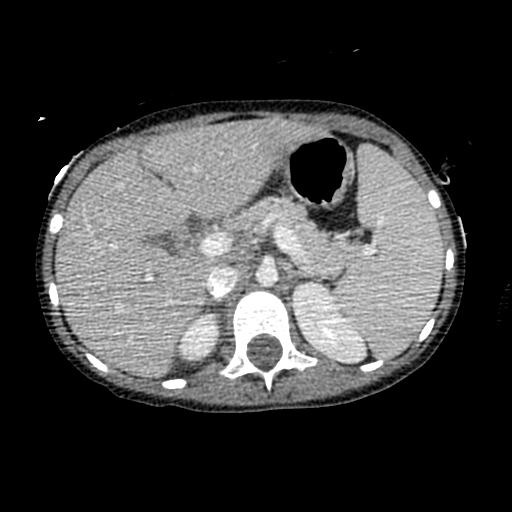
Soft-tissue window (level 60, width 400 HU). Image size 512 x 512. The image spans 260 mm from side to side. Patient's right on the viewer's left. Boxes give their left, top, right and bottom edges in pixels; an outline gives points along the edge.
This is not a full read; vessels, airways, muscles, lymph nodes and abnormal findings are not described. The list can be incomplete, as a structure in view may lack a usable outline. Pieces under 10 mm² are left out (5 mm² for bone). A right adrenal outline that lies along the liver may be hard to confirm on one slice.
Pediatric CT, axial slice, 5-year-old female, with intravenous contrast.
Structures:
| Organ or tissue | Where |
|---|---|
| Vertebral canal | outline (258, 337) (270, 337) (274, 339) (279, 346) (278, 359) (269, 368) (258, 367) (251, 361) (249, 357) (248, 345) (252, 340) |
| Liver | outline (259, 119) (293, 121) (324, 130) (288, 145) (253, 198) (240, 208) (218, 217) (193, 219) (153, 239) (159, 247) (177, 257) (226, 259) (208, 271) (206, 299) (179, 333) (166, 371) (156, 376) (144, 376) (106, 361) (73, 330) (58, 288) (57, 250) (72, 196) (99, 165) (132, 146) (181, 130) |
| Spleen | outline (362, 142) (387, 154) (414, 180) (432, 210) (442, 248) (441, 280) (431, 310) (407, 347) (388, 359) (375, 357) (365, 336) (341, 309) (334, 292) (351, 266) (362, 258) (370, 257) (375, 250) (372, 235) (357, 217) (357, 149) |
| Stomach | outline (319, 134) (332, 134) (344, 140) (354, 158) (354, 173) (344, 198) (336, 207) (325, 210) (310, 209) (294, 199) (280, 173) (280, 161) (287, 149) |
| Pancreas | outline (263, 198) (290, 200) (299, 212) (326, 237) (337, 242) (355, 244) (357, 255) (338, 277) (327, 277) (321, 273) (309, 256) (295, 223) (285, 213) (277, 211) (234, 228) (226, 227) (227, 219) |
| Right kidney | outline (207, 313) (211, 314) (215, 318) (217, 325) (217, 340) (215, 345) (203, 357) (194, 361) (184, 361) (180, 357) (179, 353) (179, 344) (182, 336) (194, 320) |
| Left kidney | outline (301, 282) (316, 282) (329, 290) (339, 312) (365, 343) (366, 356) (362, 361) (354, 364) (338, 362) (319, 352) (305, 339) (297, 325) (293, 310) (293, 291) |
| Bone | left=49, top=283, right=58, bottom=304; left=50, top=214, right=62, bottom=232; left=86, top=354, right=107, bottom=371; left=163, top=379, right=185, bottom=388; outline (256, 291) (267, 292) (281, 301) (287, 313) (289, 336) (295, 349) (317, 360) (314, 365) (306, 366) (301, 370) (292, 367) (275, 371) (269, 388) (263, 375) (275, 367) (282, 356) (283, 348) (274, 335) (265, 332) (254, 335) (246, 344) (247, 358) (257, 369) (256, 371) (233, 378) (221, 373) (229, 364) (236, 348) (233, 327) (236, 307) (244, 296); left=361, top=360, right=382, bottom=371; left=419, top=319, right=434, bottom=340; left=428, top=190, right=440, bottom=207; left=445, top=250, right=453, bottom=269 |
| Body surface (skin) | outline (264, 98) (329, 100) (356, 106) (394, 128) (433, 167) (447, 189) (465, 234) (463, 290) (451, 326) (433, 354) (410, 375) (382, 391) (339, 405) (251, 413) (206, 413) (146, 405) (119, 397) (89, 379) (64, 356) (44, 319) (36, 286) (36, 244) (52, 185) (66, 163) (81, 150) (101, 136) (153, 110) (206, 100) (256, 101) |